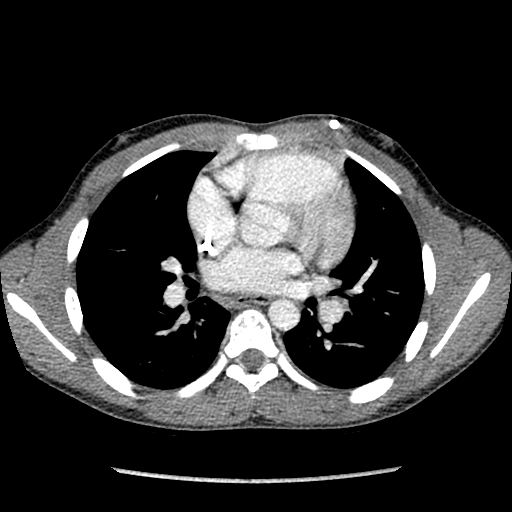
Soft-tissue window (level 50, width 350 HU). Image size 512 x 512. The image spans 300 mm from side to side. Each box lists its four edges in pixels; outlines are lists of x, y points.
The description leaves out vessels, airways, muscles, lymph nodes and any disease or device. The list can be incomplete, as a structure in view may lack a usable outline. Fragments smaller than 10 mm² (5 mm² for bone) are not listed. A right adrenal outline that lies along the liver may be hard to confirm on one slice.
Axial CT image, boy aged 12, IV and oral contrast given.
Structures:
Spinal canal at left=241, top=348, right=264, bottom=369. The right lung is at outline (175, 152) (205, 152) (210, 157) (197, 171) (185, 200) (185, 219) (195, 244) (195, 253) (187, 261) (191, 267) (186, 269) (186, 263) (170, 253) (159, 261) (157, 269) (174, 276) (161, 294) (161, 304) (170, 310) (178, 308) (180, 311) (172, 317) (154, 307) (171, 324) (153, 331) (151, 335) (161, 336) (165, 342) (169, 335) (189, 325) (196, 342) (198, 328) (210, 321) (207, 317) (194, 317) (190, 312) (189, 306) (199, 298) (209, 299) (229, 318) (215, 355) (197, 376) (173, 387) (157, 387) (136, 381) (120, 370) (88, 330) (78, 293) (78, 257) (90, 222) (110, 193) (131, 174) with a hole (126, 246) (129, 248) (126, 252) (105, 249) with a hole (154, 356) (156, 360) (152, 364) (137, 365); left=186, top=279, right=196, bottom=299. The left lung is at outline (350, 160) (390, 190) (408, 214) (419, 243) (423, 292) (415, 324) (397, 354) (368, 381) (340, 387) (320, 381) (303, 370) (288, 352) (284, 336) (300, 323) (306, 311) (315, 321) (313, 334) (307, 340) (318, 338) (326, 351) (334, 346) (366, 347) (358, 341) (335, 341) (328, 336) (347, 314) (354, 314) (356, 309) (351, 303) (359, 300) (365, 291) (364, 285) (381, 259) (370, 255) (369, 264) (351, 286) (346, 286) (342, 278) (333, 274) (348, 255) (363, 220) (360, 202) (348, 174) (347, 162). The heart is at outline (274, 149) (312, 152) (326, 159) (341, 173) (349, 187) (355, 213) (349, 247) (329, 271) (327, 282) (305, 297) (209, 289) (200, 276) (198, 249) (187, 212) (193, 186) (204, 172) (218, 164) (253, 152). The esophagus is at left=235, top=295, right=271, bottom=306. Bones: outline (9, 294) (14, 294) (23, 300) (34, 311) (43, 326) (49, 333) (73, 354) (74, 359) (68, 358) (48, 339) (33, 322) (17, 312) (8, 300); left=66, top=289, right=81, bottom=330; outline (83, 220) (85, 220) (87, 223) (83, 240) (76, 255) (72, 259) (69, 259) (68, 242) (70, 236) (75, 227); outline (95, 360) (103, 360) (118, 370) (125, 377) (129, 385) (131, 394) (124, 394) (107, 383) (96, 370) (94, 366); outline (170, 145) (173, 145) (174, 147) (134, 171) (126, 173) (126, 170) (141, 158) (156, 150); outline (247, 310) (254, 310) (262, 315) (269, 325) (271, 339) (278, 353) (270, 357) (257, 348) (247, 348) (234, 357) (228, 357) (221, 370) (207, 385) (190, 395) (183, 395) (181, 392) (186, 386) (205, 375) (218, 363) (230, 341) (230, 327) (232, 323); outline (267, 364) (274, 364) (277, 367) (277, 373) (274, 377) (263, 383) (254, 391) (251, 391) (241, 382) (230, 377) (226, 372) (230, 366) (236, 365) (239, 366) (245, 374) (255, 375) (258, 374); left=238, top=134, right=276, bottom=149; outline (280, 355) (282, 355) (285, 358) (289, 365) (298, 374) (311, 384) (310, 387) (293, 379) (280, 366) (278, 363) (278, 358); outline (349, 152) (359, 156) (384, 173) (395, 183) (398, 190) (394, 191) (391, 189) (366, 167) (352, 157) (349, 154); outline (381, 378) (387, 378) (391, 381) (390, 386) (381, 395) (362, 403) (356, 403) (352, 400) (352, 396) (358, 388); outline (422, 322) (425, 323) (427, 326) (425, 336) (419, 349) (415, 355) (409, 360) (406, 358) (406, 346) (408, 340) (415, 328); left=422, top=247, right=435, bottom=291; outline (484, 274) (487, 274) (489, 276) (488, 283) (484, 291) (465, 311) (440, 350) (436, 354) (432, 355) (432, 351) (444, 336) (471, 289) (480, 277). Skin surface at outline (189, 113) (214, 114) (248, 122) (267, 122) (300, 114) (334, 114) (361, 122) (396, 141) (448, 201) (480, 219) (510, 242) (510, 299) (491, 344) (461, 373) (412, 408) (388, 419) (343, 429) (161, 429) (106, 415) (38, 379) (20, 355) (1, 299) (1, 247) (42, 220) (57, 205) (86, 162) (114, 136) (159, 118).